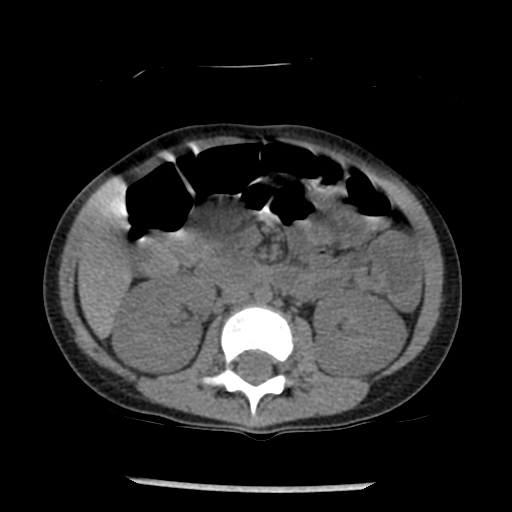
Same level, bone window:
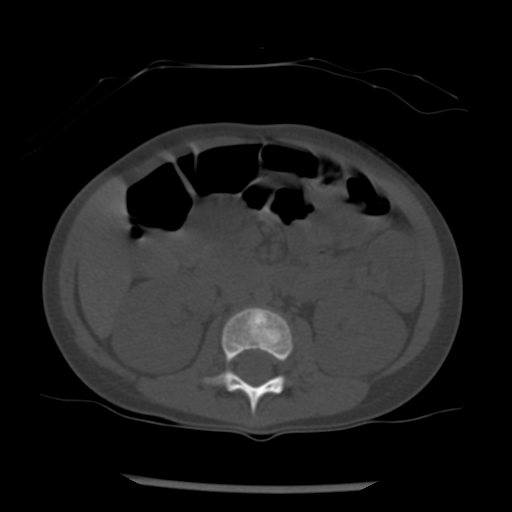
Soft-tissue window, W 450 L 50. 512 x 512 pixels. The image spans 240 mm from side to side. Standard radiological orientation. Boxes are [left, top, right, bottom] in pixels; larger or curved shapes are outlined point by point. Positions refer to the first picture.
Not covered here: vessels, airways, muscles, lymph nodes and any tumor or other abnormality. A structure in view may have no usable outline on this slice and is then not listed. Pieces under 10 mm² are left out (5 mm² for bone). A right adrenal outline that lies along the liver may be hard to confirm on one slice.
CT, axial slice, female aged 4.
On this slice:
Liver: outline 117,192 122,196 123,242 131,275 113,312 109,330 101,339 91,328 82,307 79,293 79,254 97,212. Duodenum: [194, 256, 261, 287]. Small bowel at outline 275,141 298,142 356,164 402,208 415,230 423,268 422,290 411,312 400,311 394,306 386,294 377,267 370,261 354,269 348,288 329,291 313,303 275,288 267,280 263,264 281,260 286,255 287,245 282,229 273,220 265,220 258,225 263,239 257,248 256,259 212,253 192,267 181,263 160,234 179,234 202,201 243,194 249,184 262,175 262,153 268,144. The large bowel is at outline 234,142 262,144 259,174 240,193 215,195 197,201 179,231 168,233 149,227 171,249 178,268 158,275 137,275 132,268 125,232 126,222 131,221 125,211 127,189 170,158 199,148; [353, 264, 383, 292]. Right kidney at outline 180,272 203,276 216,288 194,356 184,367 165,373 146,373 125,365 116,356 110,340 120,304 138,284. The left kidney is at outline 338,291 376,294 403,320 407,328 405,343 397,356 381,369 366,375 342,376 328,373 321,367 315,349 314,311 322,298. Bone: outline 227,370 230,370 245,382 253,386 258,386 271,378 282,376 284,379 283,388 279,393 268,392 261,396 257,401 253,412 250,406 250,400 243,391 239,389 230,391 222,383 213,383 208,382 206,380 209,378 214,378; outline 254,307 274,312 287,323 292,348 285,359 279,360 261,349 245,349 229,361 226,359 222,347 222,333 226,323 238,312. Body surface (skin) at outline 198,124 307,126 331,132 386,158 412,178 429,197 445,222 457,252 461,270 461,309 445,358 412,397 374,419 351,427 252,435 194,429 125,409 99,395 76,374 52,334 42,293 46,256 56,226 76,195 109,166 157,136.